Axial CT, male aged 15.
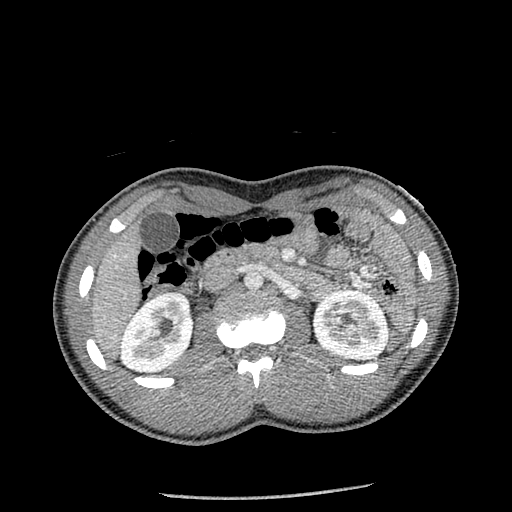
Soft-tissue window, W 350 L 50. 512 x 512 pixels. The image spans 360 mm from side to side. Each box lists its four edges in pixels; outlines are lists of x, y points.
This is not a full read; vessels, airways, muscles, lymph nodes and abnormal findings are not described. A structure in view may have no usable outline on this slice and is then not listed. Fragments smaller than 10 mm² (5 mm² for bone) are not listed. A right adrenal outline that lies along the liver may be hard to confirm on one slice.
Outlined structures:
Spinal canal: left=242, top=344, right=263, bottom=360. The liver is at outline (132, 224) (137, 241) (136, 276) (139, 297) (122, 330) (117, 357) (110, 359) (102, 351) (93, 330) (94, 290) (106, 254) (116, 239). Gallbladder at left=137, top=210, right=179, bottom=253. The pancreas is at left=246, top=243, right=273, bottom=258. Duodenum: outline (228, 247) (237, 248) (243, 253) (243, 255) (229, 263) (221, 264) (208, 269) (204, 267) (204, 261) (211, 254) (220, 249); outline (264, 258) (273, 258) (283, 264) (287, 264) (297, 268) (307, 278) (306, 283) (300, 285) (289, 281) (272, 268) (266, 266) (264, 264). Small intestine: outline (177, 211) (188, 211) (218, 215) (221, 216) (223, 220) (202, 235) (187, 242) (179, 244) (181, 239) (181, 227) (176, 215); outline (306, 213) (309, 216) (318, 239) (322, 243) (327, 245) (343, 244) (349, 248) (349, 259) (343, 266) (336, 269) (328, 267) (305, 256) (292, 247) (279, 246) (273, 242) (274, 240) (293, 234) (298, 229) (295, 218); left=306, top=273, right=334, bottom=299; outline (345, 208) (369, 211) (383, 218) (396, 231) (409, 251) (414, 271) (415, 307) (407, 333) (390, 321) (379, 301) (368, 291) (382, 265) (367, 242) (352, 239) (345, 234). Large intestine at outline (272, 214) (289, 217) (295, 224) (294, 230) (265, 241) (215, 249) (200, 262) (196, 274) (196, 289) (192, 295) (179, 289) (169, 289) (140, 304) (140, 250) (154, 255) (163, 254) (201, 238) (230, 220); left=311, top=206, right=343, bottom=243; left=386, top=328, right=403, bottom=353. Right kidney at outline (171, 291) (183, 294) (189, 303) (192, 330) (186, 348) (173, 362) (158, 372) (137, 372) (129, 369) (120, 360) (121, 341) (128, 322) (146, 302). Left kidney at outline (340, 290) (354, 290) (368, 295) (383, 312) (388, 331) (387, 342) (383, 350) (371, 359) (342, 357) (323, 348) (315, 337) (313, 319) (317, 307) (327, 296). The bones are at left=79, top=267, right=93, bottom=295; outline (89, 340) (92, 340) (94, 342) (102, 355) (105, 363) (104, 367) (98, 366) (91, 359) (86, 347) (86, 344); left=110, top=219, right=123, bottom=231; left=136, top=377, right=173, bottom=388; left=218, top=312, right=285, bottom=347; outline (263, 357) (267, 357) (271, 360) (271, 367) (262, 370) (259, 373) (259, 382) (257, 385) (255, 385) (252, 375) (249, 372) (240, 373) (238, 371) (238, 364) (242, 360) (255, 362); left=342, top=363, right=376, bottom=375; left=391, top=210, right=405, bottom=223; left=412, top=320, right=427, bottom=346; left=418, top=253, right=431, bottom=278. The skin surface is at outline (320, 165) (360, 168) (400, 186) (422, 205) (451, 252) (459, 288) (455, 322) (441, 355) (417, 387) (388, 414) (354, 429) (302, 433) (260, 425) (206, 445) (179, 445) (155, 439) (127, 427) (103, 411) (70, 371) (58, 343) (52, 314) (58, 269) (71, 242) (90, 217) (128, 185) (167, 168) (200, 168) (243, 180) (261, 180).